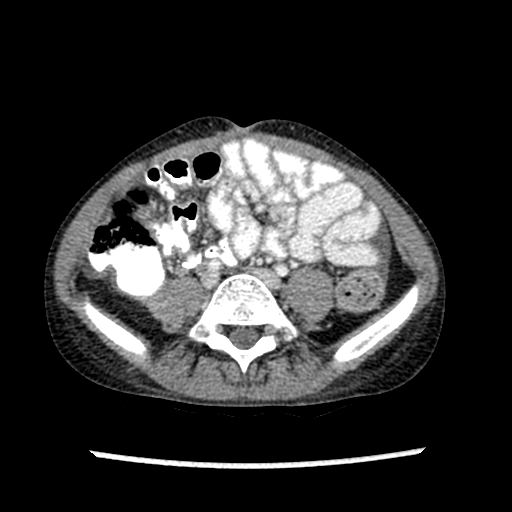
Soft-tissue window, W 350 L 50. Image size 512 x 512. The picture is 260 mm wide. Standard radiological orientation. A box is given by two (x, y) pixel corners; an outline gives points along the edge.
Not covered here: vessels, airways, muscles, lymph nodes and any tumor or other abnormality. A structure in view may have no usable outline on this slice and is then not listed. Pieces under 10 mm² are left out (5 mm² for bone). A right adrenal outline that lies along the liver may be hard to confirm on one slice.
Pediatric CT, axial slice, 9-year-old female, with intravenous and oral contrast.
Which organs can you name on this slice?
Small intestine and large intestine.
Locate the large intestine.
Outline (130, 186) (145, 187) (153, 198) (153, 209) (142, 220) (158, 242) (164, 271) (161, 285) (154, 292) (141, 297) (121, 292) (116, 286) (112, 267) (108, 265) (96, 270) (86, 256) (86, 247) (95, 227) (121, 193); (335, 268)-(384, 313).
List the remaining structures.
- Small intestine: outline (241, 136) (252, 136) (281, 150) (331, 164) (347, 174) (381, 212) (379, 229) (371, 240) (379, 251) (378, 261) (373, 265) (338, 266) (327, 261) (304, 263) (294, 257) (281, 260) (257, 251) (234, 267) (223, 265) (214, 257) (202, 261) (187, 273) (173, 269) (164, 257) (159, 239) (148, 225) (159, 207) (159, 195) (144, 180) (144, 171) (169, 158)
- Bones: outline (86, 306) (95, 309) (130, 333) (141, 342) (144, 347) (144, 350) (140, 354) (130, 351) (109, 338) (96, 326) (88, 316) (86, 313); outline (240, 274) (257, 278) (295, 329) (294, 336) (287, 343) (253, 358) (245, 371) (226, 351) (212, 348) (205, 341) (190, 335) (192, 328) (211, 304) (219, 286) (230, 276) with a hole (217, 323) (271, 323) (276, 327) (285, 327) (278, 333) (262, 337) (253, 347) (242, 350) (215, 331); outline (414, 287) (417, 289) (416, 302) (408, 316) (397, 327) (356, 357) (343, 361) (339, 361) (335, 357) (337, 351) (348, 340) (390, 312)
- Skin surface: outline (201, 117) (219, 117) (242, 124) (283, 119) (314, 128) (366, 161) (417, 213) (441, 257) (445, 306) (435, 348) (425, 365) (410, 380) (385, 393) (320, 405) (205, 407) (103, 387) (81, 375) (63, 358) (50, 334) (44, 305) (46, 261) (59, 226) (81, 196) (125, 156) (156, 136)